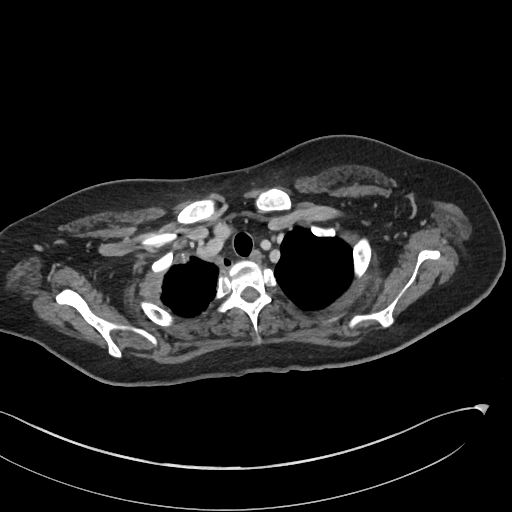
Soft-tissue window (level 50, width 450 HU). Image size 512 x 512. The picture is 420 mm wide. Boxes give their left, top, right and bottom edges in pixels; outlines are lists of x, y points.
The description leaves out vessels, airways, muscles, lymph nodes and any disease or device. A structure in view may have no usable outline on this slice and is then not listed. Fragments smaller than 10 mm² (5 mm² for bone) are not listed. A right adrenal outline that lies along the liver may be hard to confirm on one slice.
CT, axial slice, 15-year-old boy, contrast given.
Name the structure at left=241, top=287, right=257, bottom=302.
Spinal canal.
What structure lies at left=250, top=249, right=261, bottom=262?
Esophagus.
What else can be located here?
Right lung: outline (191, 256) (212, 262) (217, 266) (217, 283) (215, 296) (207, 308) (195, 317) (183, 318) (174, 314) (163, 304) (160, 294) (162, 281) (167, 271) (175, 264) (185, 263)
Left lung: outline (295, 228) (304, 228) (318, 238) (337, 238) (351, 249) (351, 280) (330, 303) (322, 307) (299, 307) (276, 280) (274, 270) (281, 255) (280, 245) (284, 237)
Bones: outline (64, 290) (71, 290) (79, 295) (86, 303) (90, 311) (97, 317) (112, 324) (129, 326) (139, 330) (143, 330) (154, 338) (155, 343) (144, 335) (132, 329) (113, 328) (108, 333) (112, 342) (119, 350) (120, 355) (117, 356) (111, 354) (109, 352) (108, 343) (95, 327) (88, 323) (73, 306) (68, 304) (59, 304) (57, 302) (56, 296); outline (143, 303) (151, 303) (165, 311) (170, 316) (171, 319) (169, 323) (167, 325) (160, 325) (153, 321) (144, 311) (142, 307); outline (170, 252) (172, 255) (171, 263) (162, 270) (154, 271) (152, 269) (152, 265); left=178, top=200, right=213, bottom=223; outline (244, 261) (256, 264) (262, 275) (264, 274) (264, 270) (271, 270) (275, 281) (274, 285) (272, 285) (268, 280) (264, 283) (264, 292) (271, 300) (257, 313) (256, 329) (250, 316) (241, 308) (234, 306) (224, 311) (220, 310) (232, 294) (232, 289) (228, 289) (223, 281) (222, 291) (224, 294) (221, 297) (217, 296) (219, 285) (218, 281) (220, 278) (227, 278) (231, 282) (233, 279) (252, 271) (250, 267) (245, 266) (232, 276) (230, 275) (229, 272) (232, 267) with a hole (248, 285) (254, 287) (261, 294) (253, 303) (248, 303) (240, 297) (241, 291); left=257, top=189, right=290, bottom=210; left=311, top=226, right=335, bottom=235; outline (423, 250) (436, 250) (440, 254) (439, 257) (436, 259) (427, 258) (419, 264) (412, 282) (397, 299) (393, 307) (391, 313) (392, 322) (384, 326) (378, 320) (374, 318) (368, 318) (362, 319) (351, 325) (351, 322) (354, 317) (368, 316) (380, 312) (387, 308) (396, 299) (399, 293) (412, 277) (416, 269) (418, 255); left=353, top=240, right=370, bottom=275
Skin surface: outline (337, 134) (371, 138) (415, 156) (440, 162) (464, 173) (479, 187) (499, 223) (505, 244) (505, 261) (493, 288) (474, 307) (398, 351) (355, 365) (246, 373) (171, 385) (133, 387) (94, 379) (33, 341) (0, 330) (0, 231) (3, 228) (61, 198) (97, 184) (130, 178) (193, 178) (238, 170) (263, 162) (302, 142)